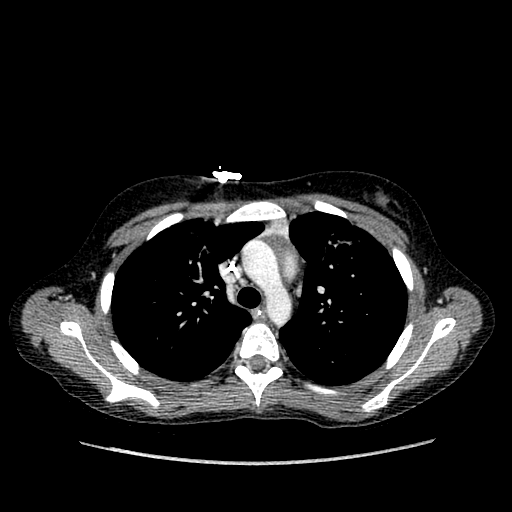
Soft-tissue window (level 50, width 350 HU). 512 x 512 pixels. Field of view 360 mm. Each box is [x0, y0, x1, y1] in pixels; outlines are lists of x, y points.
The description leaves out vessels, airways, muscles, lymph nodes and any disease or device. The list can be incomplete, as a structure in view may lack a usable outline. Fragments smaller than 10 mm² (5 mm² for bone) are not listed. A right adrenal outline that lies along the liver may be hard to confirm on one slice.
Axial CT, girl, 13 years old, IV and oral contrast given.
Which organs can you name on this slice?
Spinal canal, right lung, left lung, esophagus and left breast.
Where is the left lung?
Outline 311,212 338,216 367,233 386,251 405,287 405,317 393,346 374,369 349,383 335,385 312,379 294,364 280,339 281,329 298,313 308,266 290,238 290,225 298,217 with a hole 331,233 340,239 349,237 355,243 324,250 322,247 with a hole 317,285 322,285 326,291 319,294 315,289 with a hole 321,301 326,307 319,314 317,310.
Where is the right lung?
Outline 198,218 217,227 242,222 261,224 263,228 258,234 217,265 229,303 239,305 238,294 243,288 257,291 259,302 247,309 251,320 241,330 227,357 205,375 180,381 146,369 127,351 114,329 112,291 119,269 132,253 160,232 with a hole 200,272 204,280 201,284 195,281 with a hole 206,290 213,296 211,299 202,294.
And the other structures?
Spinal canal: [248, 355, 267, 372]
Esophagus: [251, 307, 266, 320]
Left breast: outline 354,179 378,182 400,193 413,210 416,219 415,230 413,231 403,227 382,211 352,199 342,193 336,192 331,187 334,182
Bones: outline 63,321 73,321 80,327 83,342 88,353 107,372 124,383 147,390 157,400 158,404 154,406 148,401 136,397 127,397 116,401 109,401 107,398 111,393 112,389 112,383 110,379 87,356 82,343 76,337 66,335 61,330 60,324; [100, 274, 113, 311]; outline 112,342 115,342 120,345 136,362 137,369 135,373 132,373 124,367 113,350 111,345; outline 174,214 180,214 181,219 161,229 148,238 148,234 150,231 159,222; [227, 202, 285, 221]; outline 239,365 246,367 253,374 265,374 273,367 278,367 282,371 282,373 279,377 266,385 261,392 261,396 259,398 260,401 257,404 255,402 256,398 254,393 235,372 235,369; [240, 324, 278, 360]; outline 317,201 324,202 341,210 345,214 345,216 317,209 315,207 315,203; outline 448,317 455,320 455,323 451,330 443,337 438,338 434,341 428,348 428,350 422,360 417,365 417,367 393,386 388,393 388,397 384,405 367,411 363,407 364,404 381,393 392,381 401,377 416,363 428,344 435,325 441,319; outline 410,325 412,329 408,343 399,359 389,368 387,366 388,358 403,331; outline 394,250 400,252 405,257 410,266 413,281 413,286 411,288 404,281 394,261
Skin surface: outline 332,170 375,174 404,189 420,207 444,255 491,302 493,329 472,363 451,384 423,403 385,421 361,427 329,429 299,419 251,418 152,425 125,421 92,409 22,356 10,325 10,312 15,301 29,286 74,255 103,209 126,188 170,175 202,175 208,180 229,184 246,180 284,180